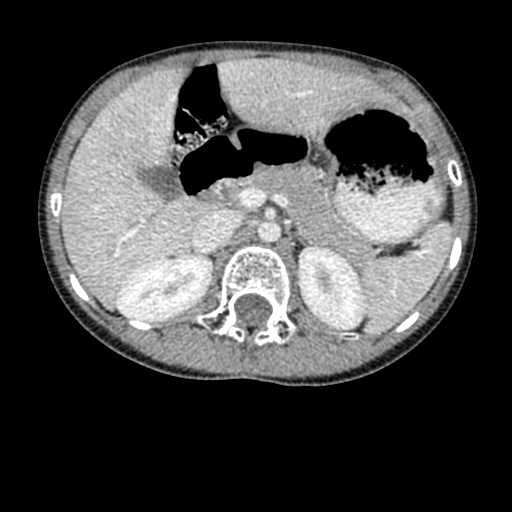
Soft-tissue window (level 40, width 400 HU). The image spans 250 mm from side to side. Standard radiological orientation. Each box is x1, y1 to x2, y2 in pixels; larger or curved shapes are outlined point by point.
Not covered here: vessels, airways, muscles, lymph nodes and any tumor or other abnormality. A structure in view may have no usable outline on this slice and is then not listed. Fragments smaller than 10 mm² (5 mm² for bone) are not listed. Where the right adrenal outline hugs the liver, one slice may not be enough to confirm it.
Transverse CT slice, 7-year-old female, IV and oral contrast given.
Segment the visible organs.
The liver is at outline [188, 65, 175, 96, 169, 151, 163, 156, 137, 161, 131, 173, 160, 200, 173, 202, 191, 197, 194, 250, 163, 250, 135, 263, 113, 284, 111, 296, 114, 307, 109, 310, 79, 276, 65, 246, 62, 208, 68, 168, 84, 135, 120, 93, 142, 80]; outline [248, 55, 286, 57, 377, 84, 410, 111, 411, 122, 392, 107, 371, 104, 308, 131, 253, 127, 228, 105, 218, 77, 220, 62]. Right kidney at outline [184, 254, 202, 256, 211, 263, 207, 287, 195, 302, 171, 316, 150, 321, 132, 319, 121, 312, 118, 302, 120, 289, 134, 268, 155, 259]. Gallbladder at x1=136 y1=164 x2=181 y2=192. The large intestine is at outline [198, 65, 214, 66, 220, 99, 238, 123, 229, 129, 208, 136, 199, 145, 187, 151, 179, 160, 176, 160, 174, 140, 180, 95, 188, 74]. The duodenum is at outline [215, 135, 227, 137, 250, 164, 251, 170, 246, 175, 220, 176, 201, 188, 197, 193, 189, 194, 180, 179, 180, 164, 188, 153]. The pancreas is at outline [257, 164, 271, 167, 305, 164, 315, 167, 321, 175, 327, 200, 336, 216, 357, 237, 377, 250, 359, 268, 350, 258, 328, 245, 305, 243, 284, 196, 257, 185, 246, 183, 212, 206, 199, 199, 199, 193, 205, 188, 226, 177, 247, 176]. Spinal canal at x1=235 y1=294 x2=270 y2=324. Stomach: outline [365, 112, 385, 112, 417, 130, 430, 143, 441, 168, 445, 201, 439, 214, 430, 226, 404, 241, 377, 243, 351, 228, 335, 210, 324, 172, 317, 164, 311, 161, 253, 163, 240, 151, 235, 140, 235, 132, 242, 128, 286, 137, 314, 134]. The left kidney is at outline [307, 247, 319, 247, 336, 252, 356, 271, 361, 283, 364, 311, 355, 326, 345, 328, 328, 323, 314, 314, 303, 301, 299, 290, 298, 256, 300, 251]. The spleen is at outline [441, 222, 450, 226, 451, 239, 436, 276, 416, 303, 397, 322, 380, 335, 368, 335, 364, 331, 368, 320, 362, 280, 364, 270, 373, 260, 400, 258, 415, 252, 422, 245, 425, 234]. Skeleton at x1=50 y1=193 x2=61 y2=215; x1=70 y1=274 x2=88 y2=300; x1=135 y1=322 x2=146 y2=327; outline [247, 247, 261, 247, 275, 253, 284, 265, 289, 289, 286, 314, 297, 333, 287, 336, 281, 343, 267, 341, 259, 344, 256, 341, 256, 336, 268, 329, 267, 322, 273, 311, 270, 302, 258, 293, 244, 293, 234, 302, 236, 320, 232, 325, 243, 330, 241, 341, 227, 332, 214, 332, 197, 319, 198, 316, 209, 314, 219, 307, 226, 267, 238, 251]; x1=396 y1=312 x2=418 y2=331; x1=448 y1=160 x2=461 y2=185; x1=449 y1=238 x2=461 y2=268. The outer skin contour is at outline [223, 40, 315, 44, 357, 52, 393, 64, 411, 75, 428, 92, 463, 146, 477, 197, 475, 244, 463, 285, 448, 312, 420, 343, 371, 374, 331, 385, 294, 386, 249, 379, 190, 379, 161, 373, 118, 354, 90, 334, 67, 309, 50, 279, 38, 233, 38, 195, 50, 146, 72, 106, 98, 78, 128, 60, 174, 46].